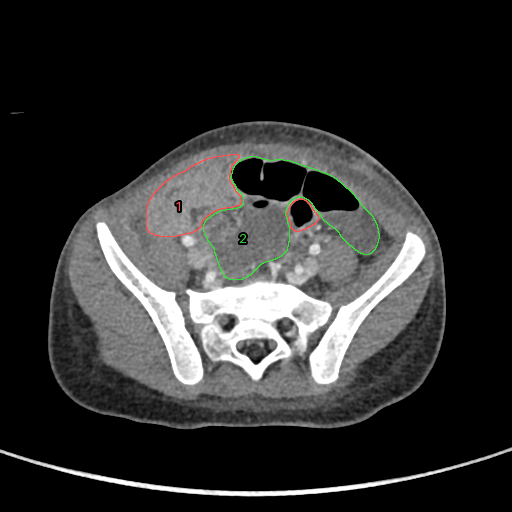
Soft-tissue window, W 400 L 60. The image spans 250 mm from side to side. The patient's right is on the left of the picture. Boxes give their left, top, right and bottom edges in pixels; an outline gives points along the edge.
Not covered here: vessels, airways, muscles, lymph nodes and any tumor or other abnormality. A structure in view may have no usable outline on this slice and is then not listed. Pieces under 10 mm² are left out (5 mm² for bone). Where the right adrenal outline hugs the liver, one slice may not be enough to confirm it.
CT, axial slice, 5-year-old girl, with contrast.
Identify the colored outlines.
1: small intestine
2: large intestine
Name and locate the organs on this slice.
Small intestine at outline (230, 154) (239, 155) (231, 166) (229, 175) (231, 183) (241, 196) (239, 205) (214, 211) (202, 221) (197, 230) (190, 233) (159, 236) (147, 230) (148, 201) (166, 180) (202, 160); outline (299, 198) (306, 200) (311, 205) (318, 215) (318, 220) (314, 224) (305, 229) (295, 231) (290, 227) (287, 211) (290, 204). Large intestine at outline (249, 156) (290, 160) (336, 178) (373, 216) (379, 233) (375, 249) (369, 254) (355, 250) (322, 219) (307, 199) (299, 196) (288, 204) (285, 212) (289, 226) (287, 250) (281, 256) (262, 263) (242, 279) (225, 277) (204, 234) (203, 224) (214, 213) (243, 203) (243, 197) (230, 176) (234, 165). The bones are at outline (99, 222) (107, 226) (120, 249) (143, 275) (159, 288) (175, 294) (174, 299) (181, 311) (184, 327) (201, 361) (202, 376) (197, 382) (184, 383) (174, 373) (164, 341) (151, 316) (112, 271) (105, 258) (98, 237); outline (255, 282) (289, 284) (331, 307) (327, 320) (307, 333) (304, 347) (297, 343) (299, 328) (293, 319) (284, 316) (272, 321) (271, 326) (286, 343) (290, 354) (269, 363) (257, 379) (237, 363) (212, 357) (202, 338) (206, 324) (191, 317) (190, 296) (186, 291) (204, 293) with a hole (223, 312) (234, 313) (239, 319) (239, 323) (225, 334) (212, 323) (214, 315) with a hole (254, 336) (267, 336) (277, 342) (277, 347) (256, 365) (235, 349) (238, 340); outline (409, 232) (416, 235) (424, 245) (422, 258) (414, 270) (384, 296) (362, 320) (345, 350) (337, 377) (329, 383) (317, 382) (312, 375) (310, 355) (320, 343) (339, 309) (362, 295) (387, 271) (401, 251). The skin surface is at outline (261, 120) (319, 128) (357, 145) (386, 167) (425, 213) (441, 250) (446, 296) (443, 337) (427, 377) (400, 401) (359, 423) (336, 428) (179, 429) (104, 415) (78, 404) (56, 381) (47, 350) (54, 273) (72, 228) (91, 206) (183, 142) (228, 124).